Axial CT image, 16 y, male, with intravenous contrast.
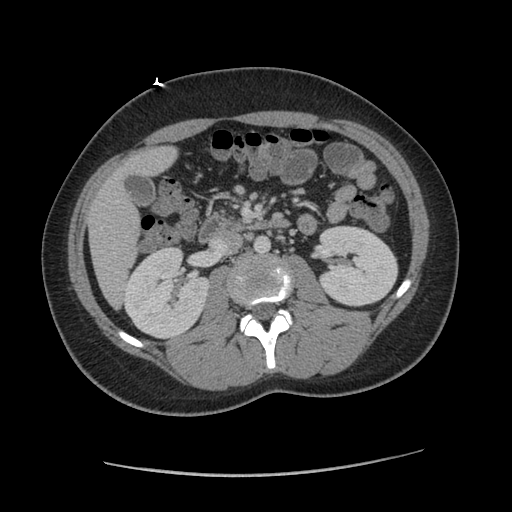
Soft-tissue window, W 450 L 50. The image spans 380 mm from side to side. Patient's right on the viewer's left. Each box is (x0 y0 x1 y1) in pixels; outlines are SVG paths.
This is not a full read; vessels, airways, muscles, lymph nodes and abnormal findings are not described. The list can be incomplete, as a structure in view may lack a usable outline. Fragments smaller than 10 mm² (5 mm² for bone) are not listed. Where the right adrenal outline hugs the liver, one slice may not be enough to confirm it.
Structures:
Liver at outline M156 146H171L176 150V157L168 167L154 174L129 172L122 177L123 190L139 217V234L121 305L115 308L104 295L94 267L87 225L88 212L99 187L124 159L140 149Z. The gallbladder is at (125 175 154 204). Duodenum at outline M279 214L285 218V222L282 225L268 231L238 232L231 229H219L215 231L212 237L205 243H201L199 241L200 229L204 222L210 216L219 215L228 220L252 222L269 219Z. Small intestine: outline M298 127L324 129L329 134L328 143H353L366 159L376 163L373 186L357 188L338 222L327 219L328 208L334 192L352 180L328 166L324 157L326 143L314 142L308 146L316 152L317 164L311 176L296 186L277 175L263 180L252 179L247 159L243 169L233 156L220 160L210 150L211 134L219 128L233 133L248 130L273 132L287 139L288 130Z; (297 213 317 236). The large intestine is at outline M164 176L177 180L181 184L184 194L194 200L198 213L195 234L191 240L184 239L179 243L144 253L140 250L141 220L154 203L158 184Z; (350 183 395 231). Right kidney: outline M163 248H178L182 255L180 269L190 277H203L208 282L201 310L194 322L170 337H159L141 330L124 307L131 274L144 260Z. The left kidney is at outline M340 226H350L373 234L393 254L397 263L395 280L381 298L351 306L336 300L324 290L321 278L335 264L322 254L321 235L330 228Z. Bones at (120 332 141 346); outline M280 310H283L289 314L291 323L289 324L287 329L281 331L277 335L274 346L275 365L274 367L270 368L266 363V351L261 342L254 335H246L240 328V323L244 317L250 315L251 319L255 320L264 331L268 332L275 317L281 314L279 313Z; (253 289 284 303); (277 270 279 273); (283 276 287 282); (396 280 409 296). Skin surface at outline M252 66L298 70L340 84L383 111L427 152L447 186L457 220L459 259L449 313L435 342L415 365L398 377L365 391L335 397L270 393L233 409L207 415H164L131 407L96 386L76 365L60 337L42 275V239L46 220L58 191L85 146L128 101L156 84L181 76Z.